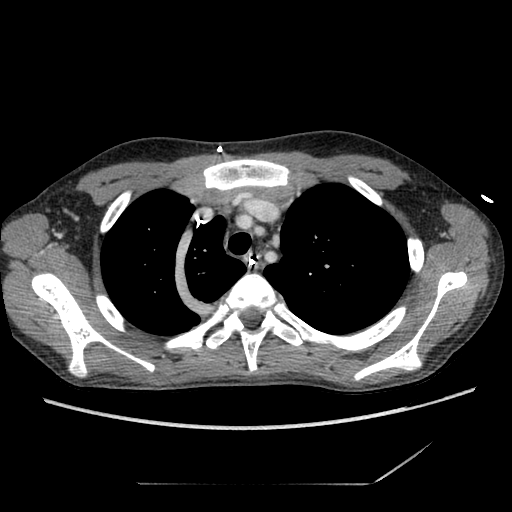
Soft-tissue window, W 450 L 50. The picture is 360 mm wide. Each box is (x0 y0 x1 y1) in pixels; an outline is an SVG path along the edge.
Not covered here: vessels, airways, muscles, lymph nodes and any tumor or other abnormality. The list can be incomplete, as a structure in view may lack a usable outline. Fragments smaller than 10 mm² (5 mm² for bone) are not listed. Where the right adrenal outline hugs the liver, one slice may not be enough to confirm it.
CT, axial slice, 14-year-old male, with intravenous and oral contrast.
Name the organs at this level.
Right lung, spinal canal, esophagus and left lung.
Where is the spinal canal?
Outline M247 307H254L260 313V320L254 326L246 325L241 319V313Z.
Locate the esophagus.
Outline M251 250L257 251L260 253L262 257L261 267L256 270H251L248 268L243 261L245 255Z; 1.6 cm².
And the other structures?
- Right lung: outline M154 190L174 192L186 198L193 207L175 248L173 281L182 304L196 314L199 321L186 331L168 335L142 329L122 314L104 284L100 260L102 245L118 219L131 204Z; outline M218 216H221L225 223L220 244L222 250L226 256L238 260L245 267V271L216 299L203 301L195 297L188 286L185 266L186 255L194 233L202 224H207Z; 62.7 cm²
- Left lung: outline M323 184L346 186L386 212L401 229L407 249L409 272L397 300L372 323L344 333L321 331L299 317L264 274L267 266L278 264L284 256L280 247V231L289 208L305 192Z; 76.0 cm²
- Bones: outline M46 273L55 276L66 287L95 331L113 346L152 364L153 370L150 371L123 353L96 340L88 342L83 348L85 373L81 375L72 372L70 364L73 352L70 338L61 320L56 316L58 313L55 308L49 302L41 299L31 285L35 276Z; outline M99 295L105 296L121 316L123 328L122 331L115 328L100 311L96 301V297Z; outline M127 191L130 193L127 204L111 226L107 230L102 231V221L109 207L118 197Z; outline M249 274H256L266 281L274 293L275 306L283 304L303 322L331 336H353L374 326L400 307L405 311L401 321L389 334L358 350L340 348L331 342L314 343L305 339L296 346L275 334L272 326L261 339L256 354V369L251 371L241 333L237 329L214 348L206 345V341L224 326V321L235 308H229L220 321L204 332L198 348L167 346L170 340L209 320L220 305L227 303L226 299L233 287Z with a hole M251 304L266 312L261 325L263 329L257 334L243 332V325L237 316L239 309H245Z with a hole M272 307L294 327H288L278 320L271 312Z; outline M244 159L262 160L285 167L288 171L287 183L285 185L275 186L244 185L224 190L216 187H206L205 169L224 162Z; outline M350 177L362 181L372 189L379 196L381 203L378 204L373 202L356 189L350 183Z; outline M460 271L466 275L467 280L465 284L459 288L448 290L440 298L435 313L417 342L416 353L420 365L412 369L395 366L389 367L356 379L354 376L359 371L395 353L415 336L433 307L437 297V285L439 279L447 272Z; outline M409 239L418 240L421 243L423 249V262L422 266L418 271L413 269L410 265L408 253Z
- Skin surface: outline M321 130L359 134L396 150L474 204L497 230L503 248V278L495 303L470 339L433 375L417 383L358 394L337 393L307 385L174 389L155 393L118 391L68 385L18 342L1 296V224L13 211L55 181L98 154L131 140L170 137L229 142Z